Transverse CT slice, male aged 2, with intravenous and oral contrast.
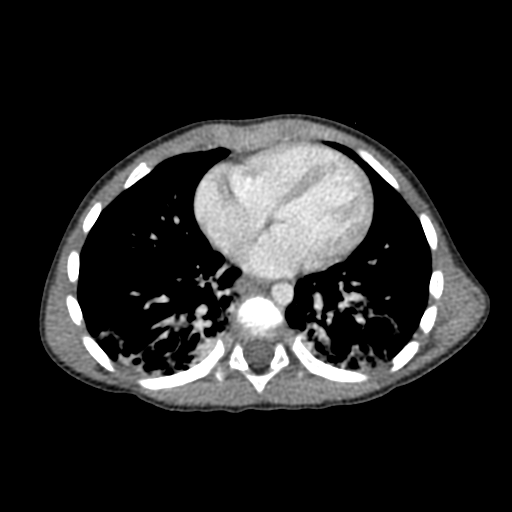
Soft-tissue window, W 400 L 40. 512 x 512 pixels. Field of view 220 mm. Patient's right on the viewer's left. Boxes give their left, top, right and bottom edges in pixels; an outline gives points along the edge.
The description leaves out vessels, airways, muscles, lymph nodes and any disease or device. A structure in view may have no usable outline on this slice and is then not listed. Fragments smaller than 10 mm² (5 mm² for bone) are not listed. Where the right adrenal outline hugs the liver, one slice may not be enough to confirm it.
Structures:
- Spinal canal: left=244, top=341, right=273, bottom=368
- Right lung: outline (216, 148) (224, 148) (228, 153) (199, 180) (193, 193) (192, 209) (199, 229) (212, 249) (223, 257) (222, 264) (213, 274) (207, 277) (200, 274) (196, 278) (200, 287) (208, 284) (218, 300) (224, 296) (229, 300) (216, 319) (221, 328) (211, 335) (205, 334) (214, 322) (206, 317) (208, 306) (201, 303) (191, 314) (174, 312) (154, 326) (164, 329) (160, 338) (181, 330) (187, 330) (189, 338) (198, 335) (197, 343) (185, 358) (177, 355) (176, 348) (169, 350) (163, 355) (165, 366) (151, 370) (144, 367) (139, 353) (126, 355) (120, 352) (112, 358) (99, 343) (107, 333) (91, 334) (78, 301) (80, 254) (86, 238) (102, 211) (157, 165) (180, 154) with a hole (162, 294) (170, 300) (144, 307) (148, 299)
- Left lung: outline (340, 148) (352, 152) (402, 198) (419, 221) (429, 248) (431, 273) (425, 306) (416, 326) (403, 334) (405, 341) (394, 354) (386, 348) (377, 353) (369, 343) (360, 343) (359, 332) (373, 318) (385, 318) (395, 334) (401, 332) (392, 317) (375, 312) (368, 295) (353, 289) (346, 290) (346, 282) (342, 279) (337, 282) (339, 298) (331, 308) (324, 307) (324, 296) (320, 291) (315, 289) (310, 294) (313, 314) (303, 328) (291, 326) (286, 318) (286, 310) (294, 301) (297, 283) (336, 264) (343, 267) (341, 274) (344, 276) (348, 269) (346, 261) (372, 225) (374, 190) (370, 178) (364, 168); left=328, top=314, right=359, bottom=357
- Heart: outline (288, 142) (324, 146) (352, 162) (369, 186) (371, 214) (361, 239) (341, 257) (299, 275) (264, 280) (242, 271) (209, 239) (196, 217) (195, 198) (202, 181) (216, 166)
- Esophagus: left=235, top=276, right=269, bottom=297
- Skeleton: left=66, top=296, right=81, bottom=324; left=67, top=252, right=78, bottom=281; left=83, top=203, right=100, bottom=231; left=83, top=337, right=112, bottom=370; left=125, top=163, right=149, bottom=187; outline (218, 340) (220, 340) (223, 345) (223, 353) (205, 375) (184, 384) (169, 388) (150, 389) (143, 386) (140, 383) (141, 380) (163, 376) (171, 376) (179, 372) (188, 370) (204, 359) (215, 347); left=216, top=373, right=221, bottom=380; left=230, top=346, right=247, bottom=370; left=238, top=297, right=281, bottom=333; outline (278, 345) (280, 345) (283, 348) (288, 362) (286, 365) (281, 367) (264, 384) (263, 388) (259, 391) (247, 377) (247, 375) (264, 376) (272, 372) (273, 370) (271, 367) (271, 362); outline (298, 336) (301, 337) (301, 343) (317, 360) (335, 368) (362, 374) (365, 378) (360, 381) (342, 382) (331, 380) (313, 373) (303, 364) (293, 350) (293, 344); left=296, top=371, right=303, bottom=380; outline (362, 151) (369, 154) (394, 178) (397, 183) (397, 187) (393, 186) (388, 182) (362, 156) (360, 153); left=392, top=342, right=418, bottom=370; left=420, top=214, right=436, bottom=248; left=420, top=306, right=436, bottom=332; left=430, top=271, right=443, bottom=298
- Outer skin contour: outline (278, 114) (316, 116) (347, 126) (385, 147) (412, 172) (486, 294) (487, 314) (474, 336) (432, 370) (381, 396) (360, 403) (315, 409) (171, 410) (130, 395) (94, 387) (61, 368) (49, 355) (41, 338) (39, 315) (42, 293) (62, 238) (92, 187) (129, 154) (183, 126) (207, 120)